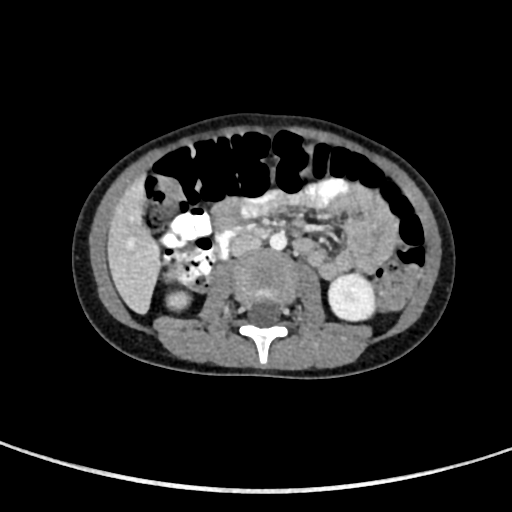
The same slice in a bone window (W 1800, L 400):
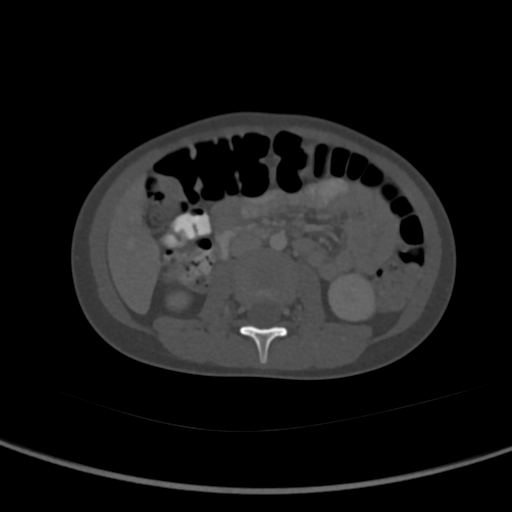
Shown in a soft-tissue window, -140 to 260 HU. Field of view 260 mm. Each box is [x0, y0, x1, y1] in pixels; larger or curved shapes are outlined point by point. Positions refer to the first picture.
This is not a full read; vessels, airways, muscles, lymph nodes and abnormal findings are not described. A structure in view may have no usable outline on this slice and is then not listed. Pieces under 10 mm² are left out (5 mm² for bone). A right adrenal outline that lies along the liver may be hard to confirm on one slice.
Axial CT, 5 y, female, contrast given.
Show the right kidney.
Outline 177,289 187,292 191,298 189,305 185,309 179,311 172,311 166,305 165,299 166,295 170,291.
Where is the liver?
Outline 142,174 140,218 145,231 159,250 159,263 149,306 145,313 138,313 125,303 116,288 108,263 107,248 110,224 116,207 129,186.
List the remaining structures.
- Large intestine: outline 280,128 301,134 306,144 324,141 361,152 408,197 423,225 426,255 417,285 401,309 379,311 372,283 374,272 394,253 398,229 396,219 378,192 343,178 310,179 293,194 281,191 274,184 256,198 233,195 218,203 201,202 178,213 161,233 149,233 142,218 142,194 146,171 155,159 173,148 204,138 247,130 270,134; outline 202,236 211,237 215,253 215,261 210,271 210,288 205,292 195,292 182,283 166,284 161,276 162,250 164,248 181,248
- Small intestine: outline 326,179 356,184 376,193 395,220 393,251 370,274 354,267 326,280 292,246 297,238 311,239 325,249 327,259 331,260 346,247 344,224 349,217 346,210 337,214 314,207 288,205 279,213 194,237 179,247 159,243 174,220 195,207 209,209 232,197 257,200 271,189 292,196 308,185
- Duodenum: outline 256,226 262,228 272,228 273,231 266,239 261,239 250,233 238,233 230,240 229,257 226,260 222,260 218,257 214,242 214,235 216,232 233,227 251,229
- Left kidney: outline 345,274 358,274 365,278 371,285 375,299 375,308 369,317 358,321 348,321 338,317 330,307 328,300 329,287 336,278
- Bones: outline 243,325 253,325 258,328 283,326 287,330 287,333 284,336 275,337 270,342 267,349 267,359 264,363 262,363 260,361 258,349 254,340 251,337 242,334 239,331 239,329
- Skin surface: outline 234,113 306,116 338,124 395,152 428,183 451,229 455,268 443,313 414,348 381,367 341,377 293,379 205,375 167,369 130,357 95,330 78,299 72,272 74,230 89,193 117,161 142,144 189,124